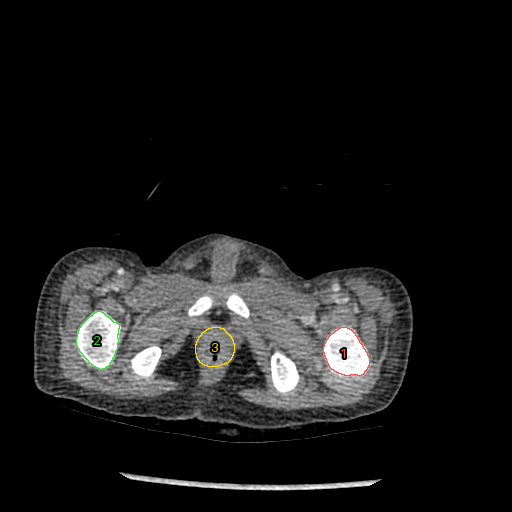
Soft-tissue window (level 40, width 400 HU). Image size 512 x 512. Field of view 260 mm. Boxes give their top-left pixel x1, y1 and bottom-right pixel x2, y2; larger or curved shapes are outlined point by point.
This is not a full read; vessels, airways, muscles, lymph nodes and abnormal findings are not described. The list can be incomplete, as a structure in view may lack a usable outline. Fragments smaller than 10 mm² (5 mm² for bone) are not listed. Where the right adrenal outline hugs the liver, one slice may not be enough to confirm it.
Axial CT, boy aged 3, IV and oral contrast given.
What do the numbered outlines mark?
1: left proximal femur
2: right proximal femur
3: rectum
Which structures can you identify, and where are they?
Rectum: x1=195 y1=327 x2=234 y2=366
Right proximal femur: x1=76 y1=310 x2=119 y2=369
Left proximal femur: x1=323 y1=327 x2=370 y2=375
Other bones: x1=131 y1=346 x2=161 y2=376; x1=189 y1=297 x2=211 y2=315; x1=227 y1=295 x2=249 y2=317; x1=271 y1=353 x2=298 y2=392
Skin surface: outline [212, 234, 259, 244, 277, 254, 297, 272, 308, 276, 345, 268, 371, 267, 384, 270, 398, 279, 411, 304, 412, 338, 405, 374, 392, 400, 375, 413, 326, 427, 266, 435, 227, 435, 185, 423, 161, 423, 105, 413, 50, 395, 38, 385, 34, 375, 33, 348, 36, 309, 44, 282, 61, 258, 81, 248, 98, 246, 119, 248, 148, 262, 157, 262, 182, 245]